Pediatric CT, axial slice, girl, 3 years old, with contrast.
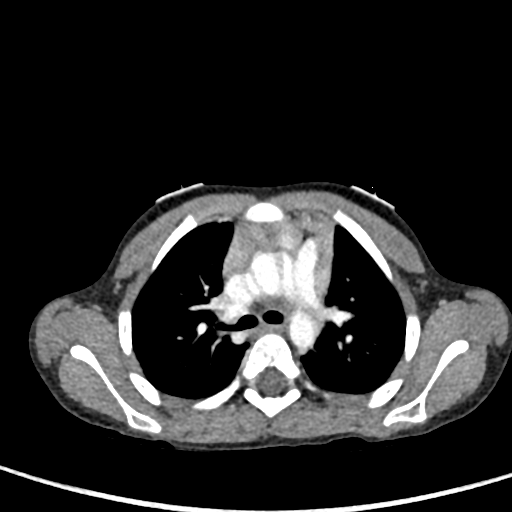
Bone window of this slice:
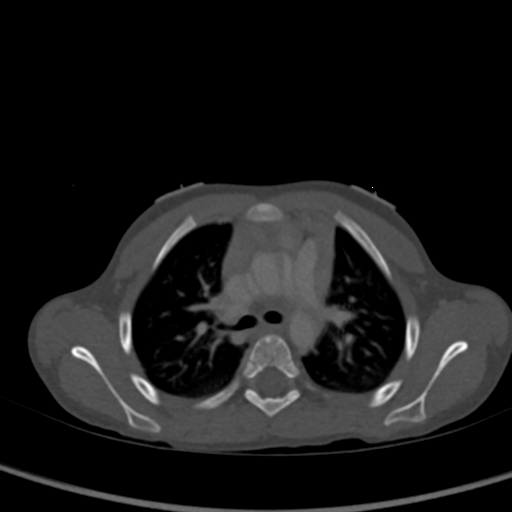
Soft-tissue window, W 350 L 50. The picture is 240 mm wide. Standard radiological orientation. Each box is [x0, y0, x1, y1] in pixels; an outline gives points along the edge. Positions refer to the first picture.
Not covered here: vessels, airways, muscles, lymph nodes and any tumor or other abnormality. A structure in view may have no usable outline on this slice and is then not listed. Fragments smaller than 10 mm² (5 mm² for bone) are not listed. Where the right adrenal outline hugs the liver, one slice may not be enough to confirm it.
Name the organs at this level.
Right lung, heart, thymus, esophagus, vertebral canal and left lung.
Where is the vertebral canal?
At [258, 368, 286, 395].
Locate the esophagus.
At [250, 324, 284, 337].
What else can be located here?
- Right lung: outline 213,222 229,223 232,231 222,262 222,288 209,298 205,306 224,326 219,335 227,336 236,345 245,345 245,349 228,384 209,395 187,398 158,389 146,377 132,343 132,312 141,290 169,251 190,231 with a hole 201,322 208,327 199,335 196,328
- Heart: outline 285,224 291,224 313,236 319,244 321,254 314,267 314,280 321,306 313,312 283,302 261,302 240,309 225,306 221,302 221,295 227,279 244,272 256,251 273,251 278,232
- Thymus: outline 281,220 319,220 332,223 330,273 323,299 319,295 315,277 315,268 322,256 320,242 313,234 302,231 290,222 283,223 277,230 272,250 259,248 254,250 242,272 227,277 223,276 224,261 235,234 235,222 268,223
- Left lung: outline 340,228 351,236 382,273 397,295 405,320 403,348 397,361 381,383 363,392 323,387 310,377 302,362 304,356 315,350 329,326 342,332 355,317 349,309 327,302 334,267 335,237 with a hole 346,332 351,333 354,340 340,351 335,339
- Bone: outline 75,345 83,346 93,354 105,376 119,396 135,411 155,421 160,427 158,432 150,431 139,427 133,427 129,424 124,409 111,392 102,377 87,362 75,358 71,354 70,350; [119, 312, 131, 354]; outline 132,373 137,374 145,379 155,389 159,399 159,403 154,404 150,402 140,393 130,378 130,374; outline 190,215 196,223 195,226 183,234 169,248 156,266 153,268 152,266 154,260 161,247 173,231; outline 235,381 237,381 238,383 237,387 224,401 217,406 212,408 195,407 200,402 229,388; [243, 334, 298, 378]; outline 249,388 254,390 263,399 267,397 281,398 292,389 296,389 299,392 299,396 291,403 273,415 269,416 245,397 244,393; [246, 203, 282, 221]; outline 338,211 355,222 368,235 385,260 389,268 391,277 389,277 386,274 361,243 334,217; outline 399,379 401,380 401,383 398,389 386,402 375,407 371,407 369,405 372,396 376,390 388,382; outline 458,340 466,341 468,347 464,352 459,353 448,362 427,391 424,401 424,411 426,416 425,418 421,421 415,422 408,420 398,420 385,425 384,420 391,411 408,404 421,394 431,379 446,348 450,344; [405, 316, 419, 360]
- Body surface (skin): outline 314,181 343,184 372,202 395,211 413,231 440,272 453,280 484,288 510,303 510,367 472,411 428,433 391,441 346,440 309,447 204,453 103,429 79,419 58,402 32,360 29,338 34,319 52,300 95,280 128,229 151,205 204,184 272,186